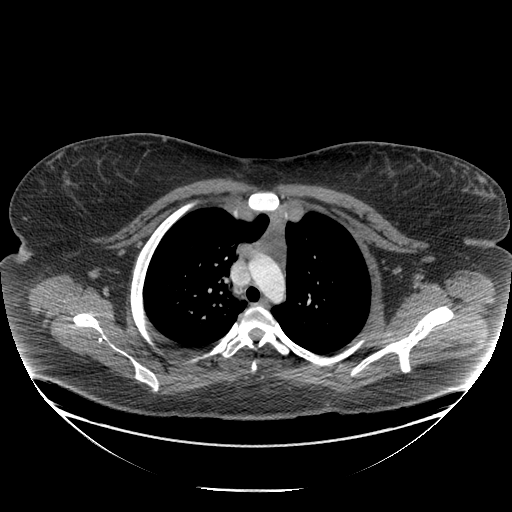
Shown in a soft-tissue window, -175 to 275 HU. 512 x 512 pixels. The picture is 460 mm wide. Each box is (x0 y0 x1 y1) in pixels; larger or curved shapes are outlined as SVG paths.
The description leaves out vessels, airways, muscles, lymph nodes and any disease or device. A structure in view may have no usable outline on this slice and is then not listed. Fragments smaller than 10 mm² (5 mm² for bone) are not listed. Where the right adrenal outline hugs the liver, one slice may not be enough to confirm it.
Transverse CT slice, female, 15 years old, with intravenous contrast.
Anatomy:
- Right breast: outline M126 133L159 134L219 152L231 158L240 170L237 174L179 185L107 233L51 242H27L18 238L9 217L10 202L21 180L39 160L79 140Z
- Right lung: outline M201 208H220L235 220L244 222H252L263 214L267 217V225L256 240L239 241L235 245V259L228 274L221 278L232 296L239 302H245V307L221 337L193 346L175 341L157 329L147 315L143 290L149 265L165 234L181 218Z
- Spinal canal: (248 327 264 340)
- Left lung: outline M309 212L327 216L347 230L364 260L370 284L369 309L361 329L345 345L325 353H316L295 343L272 312L274 307L287 300V225L297 224Z with a hole M309 292L313 300L307 306L306 300Z
- Left breast: outline M354 141L430 148L477 166L498 184L504 195L509 216L507 234L495 243L433 239L407 229L348 191L310 179L296 166L299 157L313 150Z
- Bones: outline M81 313L93 314V317L98 322V325L102 330V333L108 338L114 347L124 352L141 366L150 371L157 380L158 388L155 390L151 385L145 381L137 379L136 368L131 359L110 346L103 337V335L97 329L90 326H77L73 318Z; outline M189 204L191 205L164 232L154 248L147 264L141 289V299L144 326L150 341L149 342L140 332L132 315L130 296L136 263L143 248L157 228L177 210Z; outline M253 306H260L266 310L283 333L297 346L323 358L338 356L360 341L362 342L353 352L338 361L327 365H319L295 353L287 345V353L280 352L269 341L261 346L259 345L264 331L259 327H255L248 333L253 347L244 345L227 357L221 352L210 354L233 326L241 323L245 318L246 311Z with a hole M275 334L286 344L285 346L276 341Z; (249 193 278 210); (252 362 256 370); outline M442 306L447 307L453 313V317L444 324L435 326L410 349L408 353L410 369L408 371L405 372L402 370L400 366L399 355L396 352L389 351L368 363L354 375L351 374L353 369L369 356L389 344L407 337L425 315L430 311Z
- Skin surface: outline M134 132L171 136L242 158H283L346 142H390L439 149L484 171L499 185L508 211L510 228L503 245L511 252V288L495 347L478 378L435 421H423L358 439L309 446L225 448L189 445L130 435L67 418L30 376L9 323L1 290L0 260L19 244L9 219V205L27 172L52 152L81 140Z